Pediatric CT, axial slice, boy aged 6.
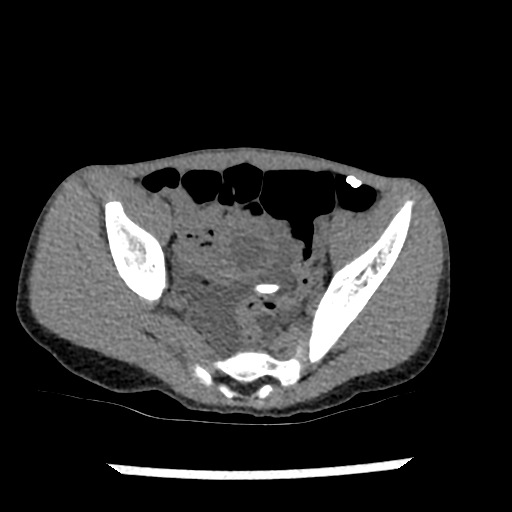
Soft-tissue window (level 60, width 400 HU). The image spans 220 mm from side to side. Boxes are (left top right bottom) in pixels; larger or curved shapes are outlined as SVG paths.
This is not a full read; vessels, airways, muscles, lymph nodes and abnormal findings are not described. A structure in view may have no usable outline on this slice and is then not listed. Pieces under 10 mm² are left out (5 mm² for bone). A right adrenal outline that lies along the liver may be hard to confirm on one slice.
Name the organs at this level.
Small bowel, bladder, rectum and large bowel.
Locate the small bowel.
Outline M243 161L261 169L256 201L270 220L285 227L295 250L290 257L273 265L270 242L261 231L232 227L225 237L227 262L234 271L250 275L253 283L202 287L197 275L187 277L182 274L173 257L176 234L172 202L146 190L140 178L169 165L183 170L219 169Z.
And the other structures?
Bladder: (227 228 269 272)
Rectum: (233 315 262 345)
Large bowel: outline M268 168L331 169L345 174V182L353 188L364 183L376 190L375 202L370 209L353 212L340 207L333 215L317 223V254L310 265L314 284L305 297L301 312L296 315L259 316L234 312L236 302L250 294L278 295L295 288L290 267L299 243L292 241L287 225L271 218L258 200L263 174Z
Bone: outline M110 201H118L125 215L150 234L161 248L165 285L156 299L149 300L136 293L127 285L117 270L110 250L105 221V205Z; (195 366 210 384); outline M250 352L266 354L277 361L295 359L300 365L299 376L293 383L286 385H284L278 377L271 374H264L250 380H244L232 376L216 365L217 362H224L238 354Z; (220 387 232 397); (259 385 271 397); outline M407 201L412 203L410 220L395 261L365 305L333 344L320 358L311 361L309 341L315 313L333 277L380 238Z
Body surface (skin): outline M204 150H275L313 160H327L366 174L405 178L421 185L429 193L447 235L451 287L439 344L429 362L414 377L389 389L367 393L329 409L303 415H218L194 411L158 393H118L99 387L67 369L28 334L16 307L22 260L44 205L64 180L90 166L139 165Z